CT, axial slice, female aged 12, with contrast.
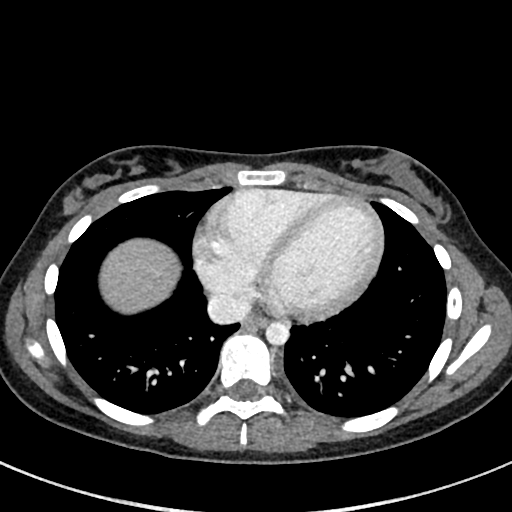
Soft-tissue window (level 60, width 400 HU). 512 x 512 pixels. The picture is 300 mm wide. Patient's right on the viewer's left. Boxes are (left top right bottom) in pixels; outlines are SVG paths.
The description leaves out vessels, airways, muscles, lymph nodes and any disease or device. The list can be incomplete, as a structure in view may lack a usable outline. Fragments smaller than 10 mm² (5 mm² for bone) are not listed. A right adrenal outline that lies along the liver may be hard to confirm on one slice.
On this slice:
| Structure | Location |
|---|---|
| Spinal canal | (228 381 260 399) |
| Right lung | outline M222 188L228 191L205 211L195 226L190 269L201 288L209 319L219 326L235 324L237 328L222 341L212 376L189 401L154 413L122 407L95 390L68 356L56 322L54 295L60 268L72 245L89 226L122 204L162 192H201Z with a hole M132 236H150L164 241L179 254L185 269L169 299L144 313L125 317L114 313L101 301L96 288V273L104 255L117 243Z with a hole M153 366L160 372L155 385L145 376Z |
| Left lung | outline M376 203L408 222L433 251L445 282L443 326L439 343L426 369L400 398L371 413L335 415L316 409L299 394L286 374L284 350L294 326L307 327L338 315L361 297L377 275L384 255L385 233L374 207Z with a hole M346 363L352 367L354 376L342 382L339 376Z with a hole M321 368L326 373L317 383L313 377Z |
| Heart | outline M249 187L349 196L368 203L381 222L383 248L377 268L365 287L339 310L312 322L285 321L257 308L240 320L225 324L215 322L207 311L209 298L193 265L194 236L201 219L216 202L236 190Z |
| Esophagus | (244 315 269 335) |
| Right breast | outline M130 153H156L170 156L181 164L184 172L181 175L144 177L112 185L91 196L76 214L67 217L59 215L58 207L62 198L77 181L103 161Z |
| Left breast | outline M387 149L397 150L411 157L414 160L410 165L413 172L451 206V214L446 223H438L431 208L406 190L379 180L348 177L342 170L341 162L344 159L381 156Z |
| Liver | outline M134 238L155 240L168 247L179 260L181 272L173 290L161 301L147 309L123 314L113 309L104 299L99 276L102 264L111 251Z |
| Skeleton | (28 343 43 357); (44 264 57 293); outline M49 319L55 323L63 342L65 349L64 364L58 359L54 353L48 339L46 324Z; outline M84 216H89L91 221L85 230L76 239L73 241H69L68 236L71 229Z; outline M96 399L105 400L131 412L142 416H146L151 419V421L143 425H133L121 422L103 412L96 404Z; outline M144 186H155L157 190L129 201L121 202L119 200L120 196L126 192Z; outline M222 396H227L235 401L243 402L259 401L265 396H270L281 406L282 412L278 413L275 411H259L243 419L229 410H222L216 412L204 424L201 425L198 422L199 414L210 405L214 404Z; (221 335 270 387); (238 170 284 185); (240 424 246 444); outline M389 408L396 409L397 411L395 415L383 425L377 428L361 432L348 431L343 428L346 422L350 420L368 416Z; outline M382 199L393 200L406 207L415 215L417 218V222L414 223L404 218L385 204L382 201Z; outline M447 339L451 340V347L448 356L440 371L431 380L429 378L430 363L442 342Z; (434 245 450 268); (447 288 461 318); outline M485 325H488L490 327V333L484 344L452 373H447L448 367L460 356L464 348L478 330Z |
| Outer skin contour | outline M148 144L254 154L361 144L391 148L416 159L449 188L482 240L510 267V385L462 421L412 443L346 459L290 465H234L172 459L99 441L43 418L1 381V270L64 181L104 154Z |